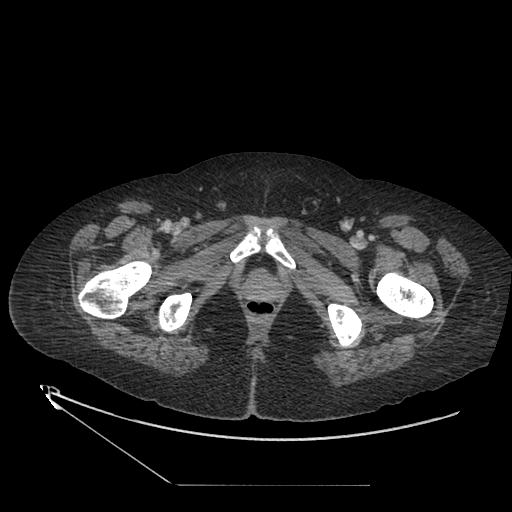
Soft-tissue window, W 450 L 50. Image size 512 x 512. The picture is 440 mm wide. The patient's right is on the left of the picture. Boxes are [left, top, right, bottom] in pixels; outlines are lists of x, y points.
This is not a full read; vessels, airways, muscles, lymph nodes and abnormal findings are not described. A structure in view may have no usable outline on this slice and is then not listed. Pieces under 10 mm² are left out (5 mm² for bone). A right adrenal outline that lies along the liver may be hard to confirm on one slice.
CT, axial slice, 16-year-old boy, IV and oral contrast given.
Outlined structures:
- Right proximal femur: outline 135,261 146,262 151,269 151,274 142,286 127,297 126,308 120,315 105,318 92,315 82,308 79,296 92,277
- Prostate: outline 260,271 268,272 275,277 278,283 279,290 276,295 258,296 245,295 242,293 242,284 246,276 249,273
- Rectum: outline 251,298 262,298 271,301 275,306 273,313 261,319 258,319 251,315 246,310 244,305 245,302
- Left proximal femur: outline 391,272 417,282 427,289 433,298 433,306 428,314 420,317 402,315 388,307 376,295 378,282 384,275
- Other bones: outline 186,292 191,294 192,299 190,309 184,323 175,330 166,331 162,329 159,325 158,316 160,307 164,300 170,295 182,294; outline 254,226 256,226 260,230 260,234 257,240 260,249 256,252 247,255 237,262 233,262 230,259 230,253 244,239 248,233 252,231; outline 269,228 271,228 273,230 272,232 277,235 286,251 292,257 295,262 294,268 292,269 284,265 266,251 265,246 269,239 269,237 266,234 266,231; outline 331,303 346,305 351,308 361,320 362,327 359,333 359,337 355,340 356,343 352,344 351,346 340,345 339,340 335,336 327,312 327,307
- Skin surface: outline 235,152 284,152 319,158 359,178 390,182 441,200 479,223 511,256 509,295 497,339 486,363 437,389 344,419 296,423 248,417 224,421 181,413 129,395 41,353 21,337 8,310 10,283 23,253 49,222 74,204 103,190 147,176 179,172 209,158